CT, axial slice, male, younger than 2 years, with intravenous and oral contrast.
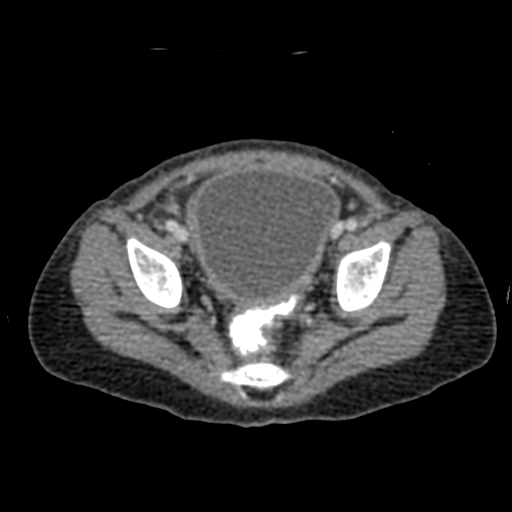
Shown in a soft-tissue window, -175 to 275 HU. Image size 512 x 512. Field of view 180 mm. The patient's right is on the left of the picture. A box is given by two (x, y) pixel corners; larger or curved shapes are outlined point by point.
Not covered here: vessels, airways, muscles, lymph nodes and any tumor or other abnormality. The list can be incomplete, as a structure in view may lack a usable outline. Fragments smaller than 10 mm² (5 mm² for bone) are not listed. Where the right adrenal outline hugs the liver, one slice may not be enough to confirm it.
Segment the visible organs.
[{"structure": "large intestine", "location": ["(268, 292)-(305, 318)"]},
{"structure": "urinary bladder", "location": ["outline (244, 166) (270, 166) (311, 174) (325, 181) (339, 199) (339, 212) (309, 279) (299, 289) (264, 303) (235, 303) (213, 285) (196, 256) (189, 225) (189, 203) (195, 189) (215, 174)"]},
{"structure": "rectum", "location": ["outline (239, 306) (269, 308) (283, 324) (282, 339) (278, 349) (264, 360) (241, 361) (230, 348) (226, 334) (225, 316) (229, 310)"]},
{"structure": "bones", "location": ["outline (131, 238) (163, 254) (174, 264) (181, 282) (181, 294) (175, 306) (169, 308) (161, 306) (148, 299) (140, 289) (134, 277) (128, 256) (127, 243)", "outline (259, 363) (267, 363) (276, 366) (286, 373) (287, 377) (277, 384) (261, 387) (257, 385) (237, 384) (222, 379) (222, 374) (224, 372) (234, 372) (248, 364)", "outline (382, 241) (389, 245) (389, 254) (379, 291) (366, 306) (351, 311) (345, 310) (340, 305) (337, 295) (337, 274) (340, 262) (348, 254) (371, 247)"]},
{"structure": "skin surface", "location": ["outline (243, 137) (293, 140) (333, 152) (361, 166) (452, 231) (473, 258) (493, 306) (494, 340) (483, 362) (467, 374) (425, 395) (361, 416) (266, 426) (237, 426) (187, 419) (72, 383) (49, 371) (32, 347) (28, 312) (38, 278) (71, 225) (99, 199) (158, 162) (196, 147)"]}]